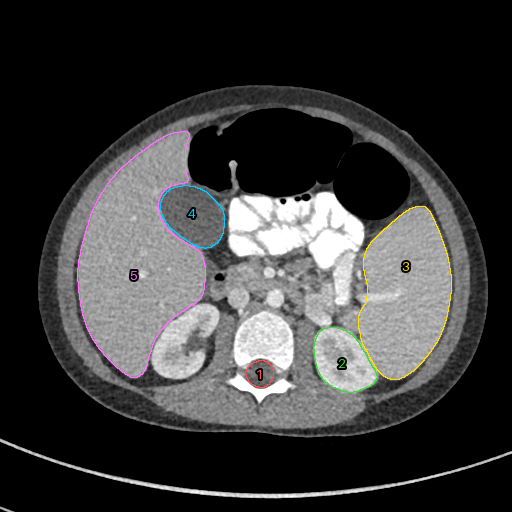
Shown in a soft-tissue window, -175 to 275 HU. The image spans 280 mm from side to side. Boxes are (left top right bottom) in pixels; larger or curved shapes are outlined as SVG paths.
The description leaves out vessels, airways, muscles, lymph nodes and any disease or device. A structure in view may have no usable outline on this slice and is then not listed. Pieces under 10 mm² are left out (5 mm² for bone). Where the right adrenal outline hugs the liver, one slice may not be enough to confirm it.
CT, axial slice, 6 y, male, with contrast.
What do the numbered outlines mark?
1: spinal canal
2: left kidney
3: spleen
4: gallbladder
5: liver
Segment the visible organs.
- Spinal canal: (245 360 273 387)
- Liver: outline M180 131L189 133L185 148L188 180L164 190L158 201V211L173 234L201 253L205 266L204 289L199 300L172 318L159 332L143 373L130 377L103 354L86 327L77 281L80 249L92 209L115 173L156 140Z
- Gallbladder: outline M182 185L195 186L206 191L223 210V233L218 242L211 247H198L190 243L172 230L162 217L160 202L163 195L170 188Z
- Spleen: outline M415 206H425L439 230L451 274L450 300L441 334L428 355L404 377L390 379L376 369L360 338L358 315L367 295L363 257L370 242L384 228Z
- Pancreas: (237 262 257 279); (335 305 359 331)
- Duodenum: outline M231 265L236 267L237 277L243 281H251L256 279L277 280L297 290L301 294L302 303L299 304L292 300L280 288L275 287L265 291H251L243 285H235L220 299L212 298L210 295V283L213 274L217 270L224 271Z
- Small intestine: outline M325 190L331 192L338 204L362 223L364 236L353 266L351 300L337 310L329 325L321 327L305 314V295L319 292L332 275L318 267L311 253L302 246L279 255H235L227 242V218L230 201L239 194L283 198Z
- Large intestine: outline M266 107L293 108L344 124L353 131L349 148L361 141L381 147L400 162L409 176L406 198L388 216L366 220L339 202L333 190V179L311 190L283 196L244 190L216 195L194 184L187 170V148L192 134L204 125L228 123L249 110Z
- Right kidney: outline M200 303L211 304L218 310L219 316L215 327L207 337H202L198 328L194 329L187 342L181 346V350L187 355L190 351L203 350L202 364L194 373L183 378H172L159 374L151 361L152 349L158 336L173 319Z
- Left kidney: outline M327 327L341 328L356 338L376 372L377 378L373 384L358 391L347 392L332 387L322 379L316 367L313 346L318 332Z
- Skeleton: outline M238 375L241 376L249 384L259 389L266 388L281 379L285 380L290 385L287 389L280 393H270L259 400L251 392L239 389L231 383V380Z; outline M261 312H268L279 317L286 323L291 332L292 359L289 365L283 369L263 357L255 358L245 365H239L234 358V343L238 329L249 318Z
- Outer skin contour: outline M242 85L311 88L342 96L373 110L407 132L444 171L465 202L481 241L487 272L483 330L473 357L460 378L437 402L414 417L378 431L343 437L302 438L251 431L163 429L128 419L98 403L69 377L54 355L40 316L38 271L48 227L67 191L103 150L146 117L194 94Z